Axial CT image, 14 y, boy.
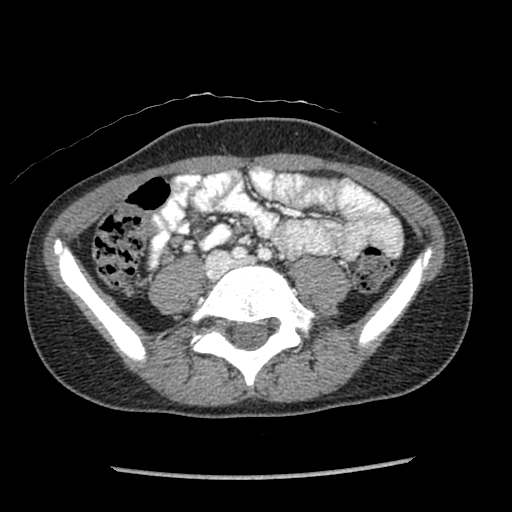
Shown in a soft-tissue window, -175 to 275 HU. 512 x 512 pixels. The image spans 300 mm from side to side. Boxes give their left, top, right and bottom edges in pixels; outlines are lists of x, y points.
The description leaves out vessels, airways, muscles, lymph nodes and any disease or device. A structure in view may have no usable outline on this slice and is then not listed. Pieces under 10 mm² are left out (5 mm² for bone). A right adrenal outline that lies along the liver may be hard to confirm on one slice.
On this slice:
- Large bowel: outline (157, 175) (166, 179) (171, 192) (166, 201) (150, 215) (151, 235) (134, 278) (133, 295) (128, 297) (109, 289) (96, 275) (92, 255) (93, 235) (105, 213) (141, 183); left=353, top=247, right=396, bottom=293
- Small bowel: outline (256, 165) (316, 179) (347, 177) (367, 188) (384, 200) (389, 210) (400, 218) (404, 236) (401, 256) (396, 259) (381, 245) (366, 244) (353, 260) (304, 254) (289, 261) (268, 239) (259, 236) (247, 216) (235, 212) (202, 213) (190, 205) (185, 210) (191, 225) (189, 234) (173, 234) (156, 269) (148, 269) (148, 251) (155, 234) (153, 217) (171, 198) (171, 178) (179, 174) (208, 175) (238, 168) (249, 196) (265, 208) (281, 214) (281, 220) (317, 218) (345, 222) (340, 213) (322, 205) (299, 209) (275, 200) (267, 201) (256, 190) (248, 174) (248, 170); left=199, top=221, right=232, bottom=250
- Bone: outline (57, 240) (61, 243) (62, 249) (66, 249) (70, 253) (86, 281) (99, 298) (139, 338) (145, 352) (141, 359) (131, 358) (119, 348) (111, 334) (88, 305) (62, 279) (59, 260) (63, 251) (58, 254) (55, 253) (54, 244); outline (243, 265) (266, 267) (279, 274) (296, 299) (313, 313) (309, 329) (294, 328) (300, 340) (298, 344) (275, 353) (258, 370) (251, 385) (246, 383) (242, 372) (224, 357) (194, 349) (194, 345) (206, 334) (217, 332) (235, 349) (253, 351) (279, 331) (282, 322) (276, 316) (248, 322) (205, 313) (193, 319) (210, 292) (216, 290) (232, 270); outline (428, 250) (431, 254) (427, 265) (424, 267) (423, 264) (421, 265) (422, 268) (419, 283) (407, 303) (385, 329) (373, 339) (362, 343) (360, 341) (360, 336) (364, 326) (389, 299) (416, 261) (418, 259) (423, 260) (424, 254)
- Body surface (skin): outline (257, 116) (296, 117) (326, 126) (419, 177) (445, 200) (465, 238) (473, 286) (467, 330) (452, 359) (435, 377) (409, 393) (281, 417) (198, 418) (123, 411) (93, 403) (66, 388) (41, 361) (25, 316) (26, 250) (40, 215) (74, 184) (174, 128)